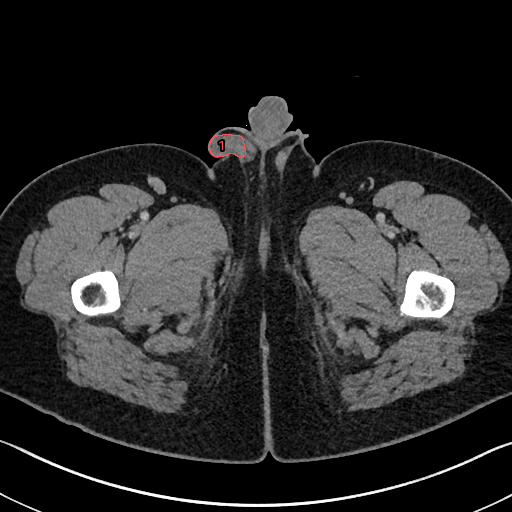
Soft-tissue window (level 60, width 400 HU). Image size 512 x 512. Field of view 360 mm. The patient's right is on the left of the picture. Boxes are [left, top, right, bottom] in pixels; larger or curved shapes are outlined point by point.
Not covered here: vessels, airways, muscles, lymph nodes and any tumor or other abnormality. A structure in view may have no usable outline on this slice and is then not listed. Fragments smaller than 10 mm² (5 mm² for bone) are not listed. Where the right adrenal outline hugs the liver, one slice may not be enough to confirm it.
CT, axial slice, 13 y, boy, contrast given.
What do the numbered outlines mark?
1: gonad (testis)
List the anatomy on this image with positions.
[{"structure": "gonad (testis)", "location": ["[208, 134, 245, 157]"]},
{"structure": "skeleton", "location": ["[72, 271, 119, 315]", "[400, 271, 454, 317]"]},
{"structure": "outer skin contour", "location": ["outline 268,97 284,102 307,149 316,157 356,142 399,142 459,160 510,194 511,396 442,429 370,453 311,463 285,463 268,457 248,465 218,465 171,459 114,445 2,395 1,209 44,172 101,150 131,144 163,144 204,157 208,153 206,144 216,133 241,126 253,107"]}]